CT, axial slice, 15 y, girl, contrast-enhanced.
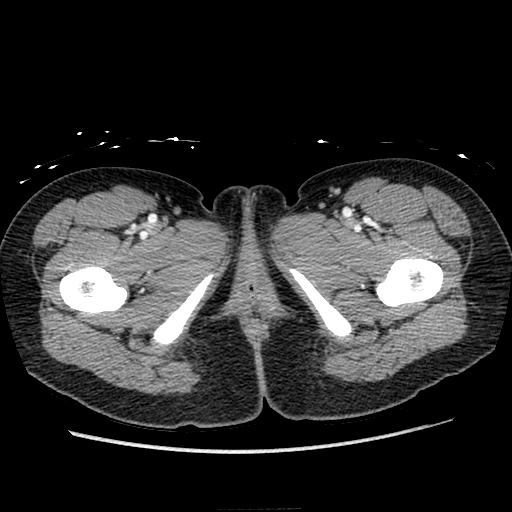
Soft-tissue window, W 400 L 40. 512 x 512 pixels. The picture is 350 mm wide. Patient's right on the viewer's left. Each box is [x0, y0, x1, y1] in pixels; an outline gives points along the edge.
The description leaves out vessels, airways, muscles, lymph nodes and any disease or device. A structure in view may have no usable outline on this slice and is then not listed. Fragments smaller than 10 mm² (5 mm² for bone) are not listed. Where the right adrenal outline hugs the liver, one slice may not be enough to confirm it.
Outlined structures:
[{"structure": "right proximal femur", "location": ["outline 92,268 103,269 113,283 125,291 124,299 119,306 109,310 84,310 71,307 63,299 60,293 60,282 62,279 72,273"]},
{"structure": "left proximal femur", "location": ["outline 398,260 424,260 438,265 441,269 442,277 437,291 432,296 420,300 394,305 385,303 377,289 386,280 390,269"]},
{"structure": "other bones", "location": ["outline 210,274 212,276 206,286 203,295 192,310 178,336 167,344 162,344 156,341 154,338 155,331 186,300 204,278", "outline 291,269 294,269 302,274 320,295 331,306 335,308 348,322 351,328 348,334 344,336 338,336 326,326 319,312 302,287 294,278 290,271"]},
{"structure": "skin surface", "location": ["outline 380,158 423,160 451,172 484,201 510,240 510,296 497,338 489,353 465,371 405,403 362,417 301,421 267,409 251,421 235,427 215,430 180,427 158,431 118,423 88,409 42,384 26,367 1,296 0,241 27,200 56,178 85,168 120,166 173,176 187,182 208,199 232,186 251,185 271,186 292,196 309,178 324,170"]}]